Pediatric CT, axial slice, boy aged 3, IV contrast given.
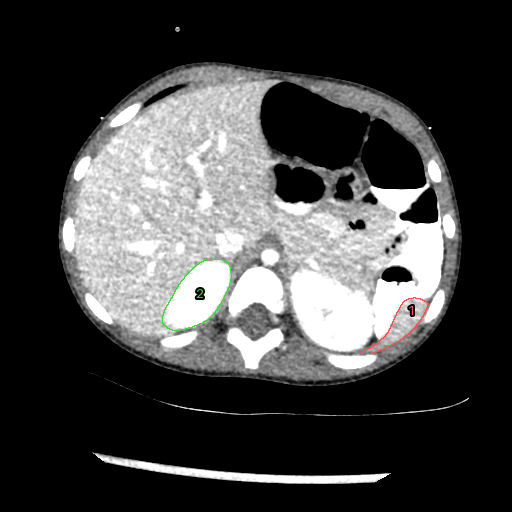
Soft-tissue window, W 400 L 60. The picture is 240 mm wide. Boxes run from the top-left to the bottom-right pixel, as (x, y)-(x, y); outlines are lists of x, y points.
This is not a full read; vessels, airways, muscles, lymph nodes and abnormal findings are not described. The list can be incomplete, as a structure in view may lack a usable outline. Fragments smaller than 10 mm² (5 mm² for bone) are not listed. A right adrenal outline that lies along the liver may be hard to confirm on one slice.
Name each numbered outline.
1: spleen
2: right kidney
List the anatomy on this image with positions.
- Liver: outline (259, 80) (272, 80) (259, 98) (256, 124) (270, 161) (266, 168) (266, 198) (280, 215) (274, 229) (254, 241) (236, 231) (219, 231) (215, 237) (217, 254) (191, 265) (165, 302) (160, 324) (171, 333) (145, 335) (129, 329) (101, 306) (78, 271) (75, 210) (80, 186) (89, 166) (114, 133) (155, 104) (200, 86); 73.3 cm²
- Right kidney: outline (214, 258) (228, 262) (231, 272) (229, 287) (215, 312) (207, 320) (192, 327) (180, 330) (167, 328) (162, 323) (162, 315) (180, 281) (196, 264); 7.2 cm²
- Spinal canal: outline (252, 303) (263, 304) (273, 320) (271, 328) (265, 334) (254, 341) (250, 339) (240, 329) (236, 318) (241, 311)
- Large intestine: outline (279, 80) (296, 82) (325, 98) (370, 112) (388, 122) (421, 153) (427, 177) (437, 189) (443, 234) (443, 259) (437, 287) (429, 299) (406, 296) (398, 304) (385, 333) (378, 339) (373, 337) (376, 320) (372, 303) (378, 275) (380, 269) (404, 249) (408, 234) (405, 230) (396, 234) (396, 212) (363, 186) (354, 168) (347, 167) (331, 174) (313, 165) (275, 160) (270, 156) (259, 129) (257, 112) (264, 92); 39.1 cm²
- Stomach: outline (274, 162) (303, 164) (329, 175) (351, 169) (359, 178) (361, 191) (358, 197) (350, 202) (328, 200) (305, 215) (285, 213) (276, 208) (268, 198) (271, 184) (268, 168); 7.9 cm²
- Pancreas: outline (286, 218) (300, 221) (312, 233) (332, 245) (356, 265) (366, 276) (372, 288) (372, 294) (369, 297) (320, 271) (316, 261) (312, 258) (294, 258) (290, 256) (277, 228) (278, 223); 6.0 cm²
- Left kidney: outline (300, 268) (319, 272) (368, 299) (372, 307) (373, 329) (364, 345) (350, 351) (335, 351) (316, 344) (306, 336) (296, 320) (290, 298) (290, 281); 11.2 cm²
- Small intestine: outline (365, 190) (385, 208) (395, 213) (395, 235) (397, 237) (404, 232) (406, 234) (406, 242) (401, 250) (378, 269) (374, 288) (366, 273) (355, 262) (298, 219) (312, 213) (326, 202) (353, 203); 10.9 cm²
- Spleen: outline (413, 297) (420, 298) (428, 303) (423, 316) (416, 326) (399, 341) (372, 353) (362, 353) (364, 349) (369, 348) (385, 335) (402, 302) (408, 298); 3.0 cm²
- Bones: (62, 217)-(74, 251); (74, 156)-(90, 180); (85, 293)-(112, 323); (109, 103)-(139, 126); (161, 331)-(196, 348); outline (232, 328) (239, 329) (252, 341) (258, 340) (270, 330) (276, 328) (279, 329) (283, 338) (277, 346) (267, 351) (260, 358) (257, 363) (257, 367) (247, 368) (245, 366) (245, 362) (241, 352) (227, 340) (228, 332); outline (253, 267) (266, 268) (273, 272) (279, 279) (283, 290) (281, 297) (284, 304) (283, 308) (281, 311) (274, 313) (264, 304) (255, 301) (233, 316) (229, 311) (228, 299) (246, 270); outline (331, 354) (349, 356) (373, 355) (375, 356) (375, 359) (370, 364) (361, 368) (345, 369) (338, 367) (329, 361) (328, 356); (424, 290)-(444, 322); (427, 160)-(441, 182); (442, 214)-(455, 238)
- Skin surface: outline (200, 62) (237, 64) (293, 77) (328, 77) (354, 82) (394, 98) (426, 126) (451, 180) (459, 215) (461, 251) (455, 287) (443, 317) (431, 334) (405, 358) (374, 375) (334, 385) (303, 386) (243, 377) (194, 375) (162, 367) (132, 354) (103, 334) (84, 313) (66, 278) (58, 240) (62, 195) (70, 167) (97, 124) (123, 98) (169, 70)